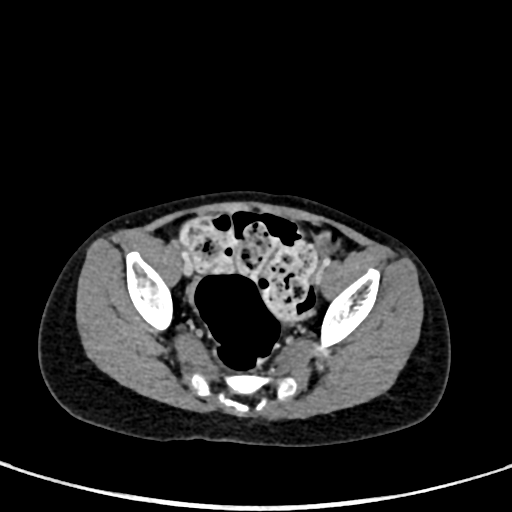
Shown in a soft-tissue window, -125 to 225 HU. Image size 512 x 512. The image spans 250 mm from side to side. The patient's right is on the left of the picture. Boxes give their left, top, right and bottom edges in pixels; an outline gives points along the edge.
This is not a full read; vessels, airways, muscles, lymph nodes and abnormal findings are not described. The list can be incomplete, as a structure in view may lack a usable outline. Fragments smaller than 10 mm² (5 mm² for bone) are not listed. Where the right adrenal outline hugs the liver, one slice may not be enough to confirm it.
CT, axial slice, girl aged 5, with contrast.
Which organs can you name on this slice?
Large bowel and rectum.
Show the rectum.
Outline (226, 272) (239, 272) (250, 277) (281, 325) (281, 337) (275, 349) (265, 363) (254, 371) (236, 372) (220, 363) (210, 336) (194, 308) (192, 291) (197, 281) (209, 274); area 15.2 cm².
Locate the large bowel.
Outline (231, 210) (271, 212) (295, 220) (309, 242) (324, 228) (341, 233) (341, 247) (321, 260) (314, 275) (317, 293) (314, 316) (299, 321) (281, 318) (266, 300) (258, 281) (243, 271) (222, 270) (204, 274) (194, 271) (190, 254) (179, 241) (180, 225) (192, 218) (216, 216); area 24.9 cm².
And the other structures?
Bone: left=126, top=252, right=171, bottom=329; left=193, top=376, right=207, bottom=395; left=224, top=400, right=245, bottom=410; left=228, top=376, right=265, bottom=393; left=279, top=379, right=295, bottom=397; outline (371, 269) (378, 272) (379, 280) (375, 300) (370, 310) (345, 337) (330, 345) (322, 345) (322, 323) (328, 308) (343, 291)
Body surface (skin): outline (225, 191) (286, 194) (320, 202) (383, 230) (417, 256) (439, 292) (450, 337) (447, 383) (429, 415) (405, 429) (360, 441) (317, 447) (258, 447) (160, 441) (127, 435) (83, 423) (56, 401) (40, 370) (38, 332) (48, 296) (76, 249) (103, 224) (123, 214) (180, 198)